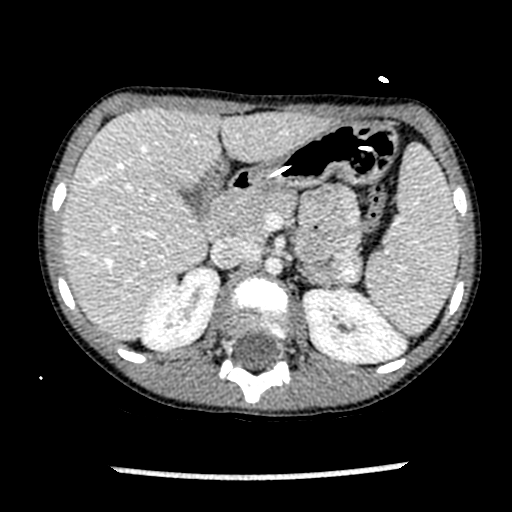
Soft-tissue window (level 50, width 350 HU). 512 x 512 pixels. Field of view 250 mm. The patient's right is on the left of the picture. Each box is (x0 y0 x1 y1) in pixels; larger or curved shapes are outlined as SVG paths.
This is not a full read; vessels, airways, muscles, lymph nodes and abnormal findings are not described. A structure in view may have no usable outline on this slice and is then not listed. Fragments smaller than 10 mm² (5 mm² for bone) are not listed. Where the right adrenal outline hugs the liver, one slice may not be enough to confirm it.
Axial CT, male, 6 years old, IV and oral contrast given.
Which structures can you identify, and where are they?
- Spinal canal: (232 334 273 370)
- Liver: outline M137 111L234 118L287 116L320 119L322 122L305 136L259 161L249 163L224 155L194 186L183 191L181 198L201 229L203 258L172 277L159 293L147 301L139 334L125 340L100 329L82 309L70 281L62 232L72 181L87 149L109 122Z
- Gallbladder: (184 191 198 205)
- Spleen: outline M413 142L420 143L429 152L447 184L456 219L457 255L453 279L435 315L421 331L408 335L376 305L368 290L365 271L396 209L402 163L408 146Z
- Stomach: outline M354 123L376 124L391 133L387 161L370 182L349 183L334 177L296 180L275 177L277 166L290 150L329 130Z
- Pancreas: outline M280 187L291 188L295 191L296 204L292 213L285 214L272 210L247 234L242 236L226 234L222 227V221L230 208L250 196Z
- Large intestine: (365 183 386 232)
- Right kidney: outline M198 266L213 268L219 277L215 300L204 330L195 341L187 345L164 350L151 349L140 336L148 304L161 294L171 280L176 277L182 281L188 271Z
- Left kidney: outline M318 289L350 290L361 294L405 339L407 345L404 351L386 361L361 364L344 362L320 352L310 338L303 302L306 292Z
- Bones: (52 183 66 210); (58 279 74 308); (118 348 142 361); outline M227 360L233 367H239L253 376H259L268 372L272 370L278 363L283 362L287 366L289 380L286 383L283 380L281 385L270 386L260 394L257 401L253 403L248 402L246 401L244 393L238 384L230 380L227 374L222 378L219 375L223 364Z; (235 277 287 310); (378 359 404 373); (449 282 463 313); (453 188 466 214)
- Skin surface: outline M139 85L201 87L253 94L397 96L429 107L448 128L463 154L475 188L481 225V270L477 291L463 325L444 352L410 383L377 403L352 411L311 417L203 413L169 407L127 387L93 361L69 335L48 296L38 255V212L50 166L71 126L102 96L119 88Z